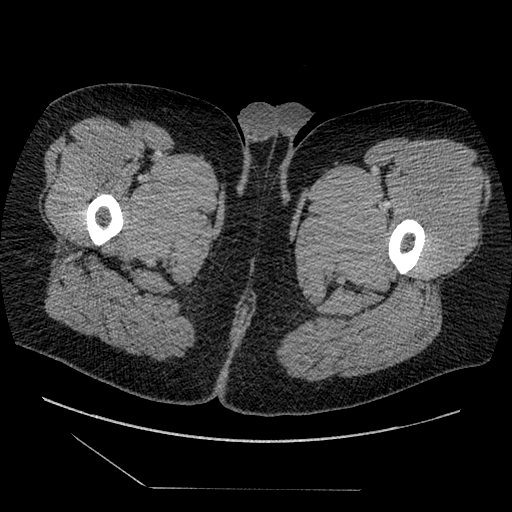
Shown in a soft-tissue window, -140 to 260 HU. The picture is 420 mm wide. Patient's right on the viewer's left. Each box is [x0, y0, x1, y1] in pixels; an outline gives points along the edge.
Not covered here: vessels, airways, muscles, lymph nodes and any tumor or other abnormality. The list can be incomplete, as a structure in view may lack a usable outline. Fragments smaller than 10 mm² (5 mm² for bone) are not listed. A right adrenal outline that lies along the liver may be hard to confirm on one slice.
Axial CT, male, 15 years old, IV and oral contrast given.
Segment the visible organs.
Gonads (testes): [240, 102, 275, 138]; [278, 104, 310, 134]; 11.4 cm². Bones: [82, 194, 123, 245]; [388, 219, 425, 273]. Skin surface: outline 109,83 145,84 174,90 204,100 230,116 236,116 250,104 258,102 297,103 309,111 313,125 398,100 435,100 463,109 475,125 493,162 510,222 510,290 489,357 479,365 445,373 354,407 310,415 263,417 237,413 217,401 174,405 144,399 19,344 8,318 0,272 1,221 14,173 32,132 51,103 74,90.